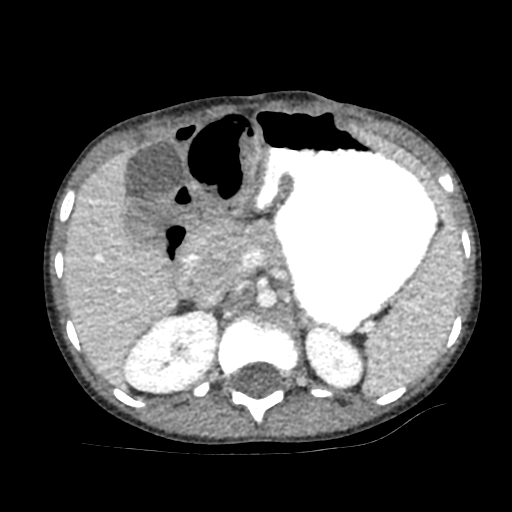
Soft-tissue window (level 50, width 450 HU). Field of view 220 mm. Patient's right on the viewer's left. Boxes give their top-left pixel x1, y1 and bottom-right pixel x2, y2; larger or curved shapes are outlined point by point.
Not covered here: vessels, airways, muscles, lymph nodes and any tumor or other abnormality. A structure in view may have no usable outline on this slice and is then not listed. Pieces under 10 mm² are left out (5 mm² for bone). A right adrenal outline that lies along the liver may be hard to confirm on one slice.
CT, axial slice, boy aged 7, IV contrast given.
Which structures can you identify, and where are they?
Liver: outline [133, 147, 121, 168, 121, 230, 129, 243, 164, 265, 175, 290, 176, 307, 151, 321, 125, 353, 120, 371, 126, 391, 106, 380, 84, 352, 67, 297, 65, 256, 67, 228, 81, 183, 103, 163]; outline [350, 123, 353, 123, 372, 134, 388, 140, 416, 156, 424, 164, 446, 198, 453, 214, 454, 223, 447, 223, 442, 220, 440, 212, 425, 182, 418, 173, 401, 160, 365, 140, 352, 128]. Large intestine: outline [231, 111, 241, 112, 253, 121, 261, 149, 259, 174, 247, 203, 248, 215, 222, 218, 216, 224, 200, 224, 181, 247, 171, 270, 127, 238, 122, 224, 126, 192, 161, 194, 178, 187, 184, 179, 186, 165, 170, 138, 172, 132, 180, 126]. Gallbladder at outline [161, 139, 169, 141, 181, 158, 183, 174, 179, 183, 169, 189, 155, 192, 142, 192, 126, 188, 123, 174, 124, 166, 128, 159, 143, 146]. Right kidney at outline [192, 311, 209, 312, 217, 323, 216, 353, 206, 374, 195, 383, 172, 392, 149, 393, 132, 387, 124, 377, 124, 363, 134, 344, 160, 318]. The duodenum is at outline [206, 224, 213, 226, 217, 231, 207, 238, 199, 248, 195, 263, 196, 276, 203, 285, 217, 281, 224, 282, 227, 286, 227, 293, 217, 304, 203, 308, 185, 297, 179, 291, 175, 279, 175, 267, 186, 243]. Pancreas: outline [223, 221, 234, 221, 248, 225, 258, 222, 268, 223, 283, 258, 283, 265, 272, 265, 268, 262, 264, 251, 255, 247, 243, 254, 240, 259, 240, 274, 233, 280, 228, 281, 220, 278, 206, 283, 202, 282, 197, 270, 198, 258, 206, 242, 218, 234, 219, 224]. The spinal canal is at x1=240 y1=364 x2=276 y2=396. The stomach is at outline [261, 109, 312, 114, 333, 111, 339, 126, 348, 128, 365, 143, 411, 170, 423, 184, 437, 213, 437, 230, 412, 276, 379, 312, 364, 319, 350, 334, 318, 323, 296, 305, 286, 261, 272, 222, 288, 190, 288, 180, 285, 180, 269, 213, 257, 214, 250, 209, 265, 154, 254, 119, 254, 113]. Left kidney at outline [317, 327, 325, 328, 344, 336, 361, 352, 364, 361, 364, 371, 355, 385, 348, 388, 334, 387, 325, 382, 314, 371, 306, 356, 305, 337, 310, 330]. Spleen at outline [445, 225, 451, 225, 457, 231, 462, 260, 461, 293, 445, 343, 437, 357, 417, 375, 382, 395, 366, 396, 362, 387, 367, 368, 368, 338, 416, 274]. The skeleton is at x1=54 y1=255 x2=63 y2=274; x1=60 y1=192 x2=73 y2=219; x1=66 y1=323 x2=78 y2=346; x1=115 y1=390 x2=142 y2=407; x1=195 y1=383 x2=208 y2=395; outline [243, 318, 249, 318, 260, 325, 269, 324, 285, 332, 293, 342, 297, 353, 294, 365, 284, 370, 266, 361, 251, 361, 231, 373, 225, 373, 218, 359, 219, 344, 226, 329, 235, 321]; outline [276, 391, 281, 392, 282, 398, 277, 403, 269, 407, 263, 413, 259, 420, 257, 420, 251, 414, 245, 405, 234, 402, 232, 398, 232, 395, 235, 392, 240, 392, 254, 399, 261, 399]; x1=313 y1=389 x2=328 y2=396; x1=378 y1=388 x2=403 y2=404; x1=439 y1=175 x2=452 y2=191; x1=448 y1=319 x2=461 y2=343; x1=462 y1=233 x2=469 y2=253. Outer skin contour at outline [277, 92, 304, 92, 389, 114, 414, 127, 444, 155, 465, 190, 479, 237, 481, 291, 473, 330, 455, 364, 429, 395, 401, 415, 359, 433, 311, 443, 229, 445, 189, 444, 159, 437, 123, 421, 99, 405, 78, 382, 58, 347, 48, 318, 43, 278, 46, 231, 54, 199, 82, 151, 101, 133, 124, 120, 194, 100].